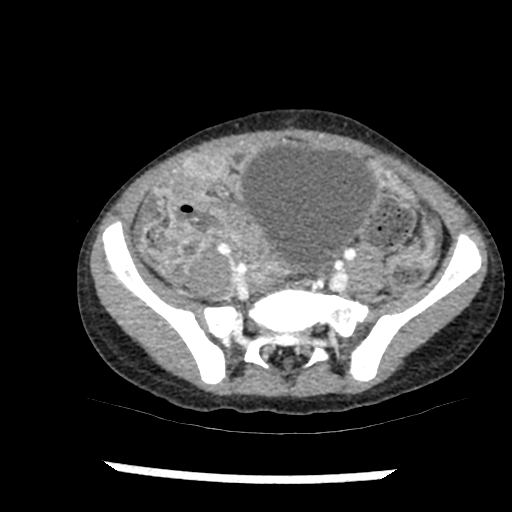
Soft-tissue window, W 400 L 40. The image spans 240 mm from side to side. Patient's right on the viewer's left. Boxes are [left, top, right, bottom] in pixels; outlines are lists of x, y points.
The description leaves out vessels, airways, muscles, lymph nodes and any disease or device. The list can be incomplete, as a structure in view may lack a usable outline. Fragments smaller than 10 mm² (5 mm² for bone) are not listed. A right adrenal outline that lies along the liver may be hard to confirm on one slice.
CT, axial slice, male aged 6, IV contrast given.
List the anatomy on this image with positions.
| Structure | Location |
|---|---|
| Small bowel | outline 237,142 262,143 241,163 235,178 235,190 241,207 272,256 248,268 232,257 225,242 218,241 202,249 191,261 183,280 174,283 161,276 138,252 133,239 138,212 152,187 176,163 200,151; outline 427,211 430,211 436,215 439,221 441,232 441,245 439,256 437,262 434,265 428,259 423,248 422,223 424,214 |
| Large bowel | outline 272,259 275,259 284,269 285,276 283,281 278,286 269,290 259,291 252,289 248,283 248,274 254,268; outline 370,157 394,170 420,200 420,244 432,270 415,289 401,292 391,290 385,279 382,253 361,241 364,224 376,205 381,190 380,182 368,163 |
| Bladder | outline 275,141 347,148 366,162 379,184 377,198 363,222 359,237 327,267 312,276 297,276 284,267 238,196 237,182 243,164 256,151 |
| Bone | outline 115,223 121,225 125,245 144,283 168,305 190,312 206,337 221,351 224,375 216,383 203,380 196,361 181,336 166,319 133,293 112,270 104,248 103,234; outline 283,290 337,296 363,305 367,313 349,335 340,334 326,322 317,322 297,331 294,343 264,343 258,350 264,365 245,358 246,345 233,333 225,342 209,329 204,316 205,310 228,306 239,318 240,334 245,341 275,336 272,329 255,320 250,312 261,299; [310, 346, 326, 363]; outline 461,235 468,237 477,248 480,257 477,270 398,329 383,352 375,374 370,379 363,381 355,378 351,372 353,352 369,335 381,317 406,310 423,299 436,286 450,262 |
| Body surface (skin) | outline 280,108 320,109 352,118 396,144 451,186 477,213 495,243 505,278 501,308 483,342 461,366 433,383 380,403 310,415 195,411 173,405 121,377 91,343 80,317 76,293 82,244 109,199 160,154 194,133 220,122 |